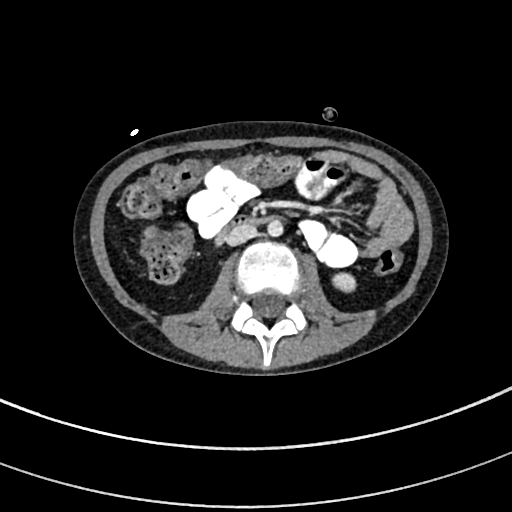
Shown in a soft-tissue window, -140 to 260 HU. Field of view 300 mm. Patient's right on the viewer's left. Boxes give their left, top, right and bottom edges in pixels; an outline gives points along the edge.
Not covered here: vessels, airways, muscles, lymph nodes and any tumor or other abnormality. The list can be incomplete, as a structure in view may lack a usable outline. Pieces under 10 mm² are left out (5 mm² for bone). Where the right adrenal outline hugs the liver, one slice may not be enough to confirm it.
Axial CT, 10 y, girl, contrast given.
Anatomy:
Large intestine at outline (188, 158) (208, 158) (212, 161) (212, 165) (204, 173) (196, 187) (186, 195) (172, 201) (163, 199) (161, 201) (161, 214) (156, 218) (128, 218) (124, 215) (121, 209) (121, 196) (126, 186) (135, 182) (137, 178) (148, 175) (151, 167) (156, 163) (177, 165); outline (178, 221) (190, 226) (194, 238) (193, 246) (189, 257) (183, 263) (178, 279) (172, 284) (159, 284) (150, 278) (148, 262) (140, 255) (140, 237) (143, 230) (151, 224) (157, 225) (162, 230) (171, 230); left=221, top=153, right=301, bottom=188; left=374, top=247, right=403, bottom=276; about 28.6 cm² on this slice. Small intestine: outline (216, 164) (223, 169) (230, 170) (239, 179) (257, 186) (261, 193) (246, 200) (233, 217) (212, 238) (208, 239) (200, 236) (198, 225) (188, 217) (186, 203) (192, 194) (205, 187) (204, 176); outline (327, 149) (364, 158) (392, 179) (397, 193) (412, 211) (414, 222) (412, 235) (400, 246) (386, 246) (373, 258) (359, 256) (348, 267) (330, 268) (318, 260) (298, 228) (298, 222) (306, 218) (319, 221) (331, 232) (341, 234) (362, 247) (373, 234) (366, 222) (376, 198) (376, 183) (355, 172) (319, 200) (303, 197) (297, 191) (294, 179) (307, 157); about 35.1 cm² on this slice. Duodenum: outline (239, 214) (244, 214) (253, 218) (261, 218) (270, 215) (279, 215) (284, 217) (287, 220) (287, 223) (284, 223) (278, 219) (273, 219) (260, 225) (253, 225) (249, 223) (235, 225) (228, 232) (226, 239) (220, 245) (215, 245) (214, 238) (217, 234); about 2.2 cm² on this slice. Left kidney: left=330, top=272, right=357, bottom=293; about 1.5 cm² on this slice. The skeleton is at outline (243, 302) (251, 309) (252, 314) (250, 316) (263, 324) (268, 330) (283, 319) (289, 318) (286, 315) (286, 311) (293, 304) (303, 315) (305, 321) (303, 328) (299, 329) (296, 333) (282, 335) (278, 338) (274, 344) (268, 365) (264, 365) (264, 353) (258, 339) (253, 334) (237, 330) (232, 324) (234, 315); outline (266, 242) (286, 247) (295, 258) (298, 277) (295, 281) (295, 289) (289, 293) (283, 293) (272, 287) (265, 287) (259, 291) (248, 293) (239, 281) (238, 267) (244, 252) (254, 244). The outer skin contour is at outline (236, 120) (293, 120) (352, 130) (396, 148) (429, 177) (447, 218) (447, 258) (431, 298) (398, 337) (378, 349) (321, 369) (288, 375) (231, 375) (173, 363) (137, 347) (119, 333) (98, 308) (80, 277) (72, 243) (76, 209) (90, 179) (109, 160) (137, 142) (187, 128).